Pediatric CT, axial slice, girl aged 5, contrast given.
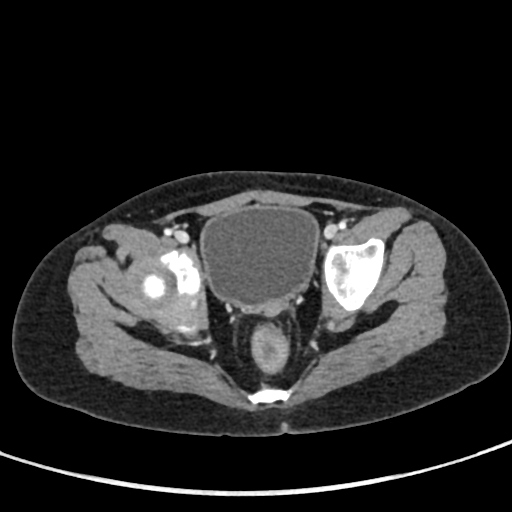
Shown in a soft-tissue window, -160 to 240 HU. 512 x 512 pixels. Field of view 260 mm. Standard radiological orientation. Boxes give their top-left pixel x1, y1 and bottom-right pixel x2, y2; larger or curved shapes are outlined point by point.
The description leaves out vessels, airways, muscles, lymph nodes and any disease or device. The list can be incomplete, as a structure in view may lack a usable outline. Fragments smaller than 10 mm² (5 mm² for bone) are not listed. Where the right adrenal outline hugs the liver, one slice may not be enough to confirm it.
Anatomy:
- Right femoral head: x1=141 y1=274 x2=165 y2=298
- Urinary bladder: outline [251, 205, 273, 205, 307, 212, 317, 222, 318, 239, 311, 274, 302, 289, 268, 303, 237, 306, 212, 291, 200, 236, 203, 225, 210, 218]
- Uterus and cervix: outline [286, 298, 289, 301, 288, 306, 283, 311, 272, 316, 264, 316, 251, 312, 245, 313, 242, 311, 243, 308, 271, 304]
- Rectum: x1=252 y1=323 x2=288 y2=373
- Other bones: outline [170, 252, 184, 254, 189, 258, 192, 265, 197, 271, 199, 276, 199, 286, 194, 293, 183, 293, 179, 291, 177, 276, 162, 260, 162, 257]; x1=251 y1=390 x2=288 y2=402; outline [373, 238, 380, 240, 383, 244, 383, 259, 379, 275, 375, 285, 361, 305, 355, 309, 347, 309, 336, 299, 326, 282, 325, 263, 327, 255, 330, 249, 335, 246, 360, 245]
- Skin surface: outline [228, 170, 307, 172, 348, 178, 397, 192, 437, 212, 475, 245, 510, 301, 510, 355, 485, 379, 410, 413, 344, 430, 272, 438, 199, 437, 128, 427, 61, 407, 33, 392, 20, 377, 14, 362, 12, 328, 22, 292, 43, 257, 82, 226, 141, 192, 185, 176]